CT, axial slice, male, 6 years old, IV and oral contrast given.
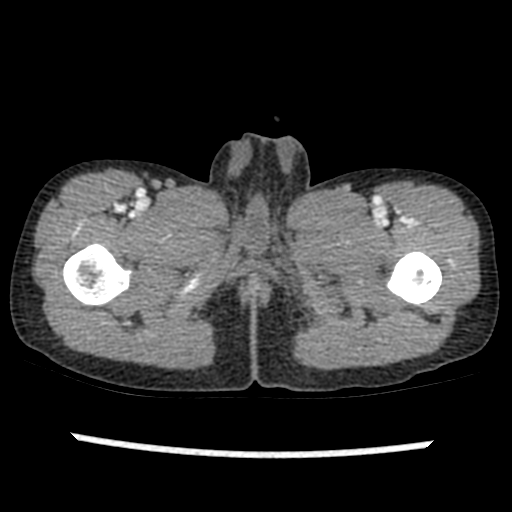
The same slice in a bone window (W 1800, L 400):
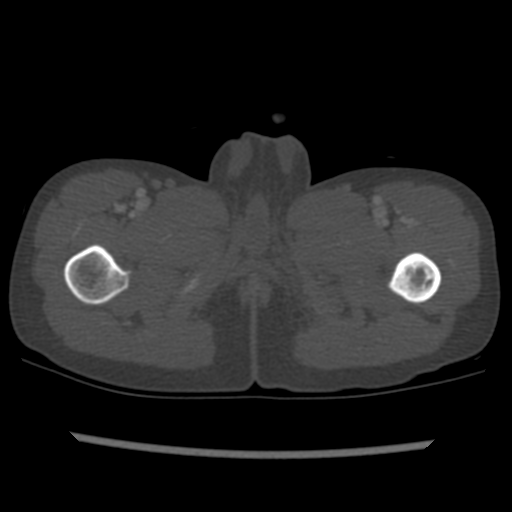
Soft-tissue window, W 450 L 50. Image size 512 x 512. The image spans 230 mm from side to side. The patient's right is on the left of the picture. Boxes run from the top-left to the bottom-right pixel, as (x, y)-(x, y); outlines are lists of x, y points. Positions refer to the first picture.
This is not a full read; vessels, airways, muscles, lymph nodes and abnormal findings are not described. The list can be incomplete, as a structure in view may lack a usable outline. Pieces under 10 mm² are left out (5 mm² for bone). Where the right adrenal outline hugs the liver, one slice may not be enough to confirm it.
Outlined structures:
Right proximal femur at outline (94, 244) (105, 249) (117, 264) (128, 273) (127, 289) (100, 304) (89, 304) (80, 300) (69, 289) (63, 274) (64, 264) (69, 258). The gonads (testes) are at outline (243, 141) (246, 141) (249, 145) (250, 157) (243, 171) (237, 174) (232, 170) (231, 166) (232, 153) (236, 145); (277, 140)-(295, 167). The other bones are at outline (412, 251) (420, 251) (433, 260) (440, 269) (442, 276) (442, 282) (435, 294) (427, 301) (420, 304) (406, 301) (392, 292) (387, 286) (397, 262). Outer skin contour at outline (252, 134) (280, 135) (294, 140) (303, 149) (312, 170) (321, 177) (371, 168) (407, 168) (442, 174) (469, 189) (489, 217) (498, 274) (497, 316) (482, 347) (464, 359) (384, 387) (331, 392) (269, 388) (167, 392) (133, 389) (91, 379) (54, 363) (22, 340) (10, 311) (12, 265) (30, 207) (49, 180) (71, 166) (91, 160) (136, 160) (198, 175) (210, 166) (226, 144).